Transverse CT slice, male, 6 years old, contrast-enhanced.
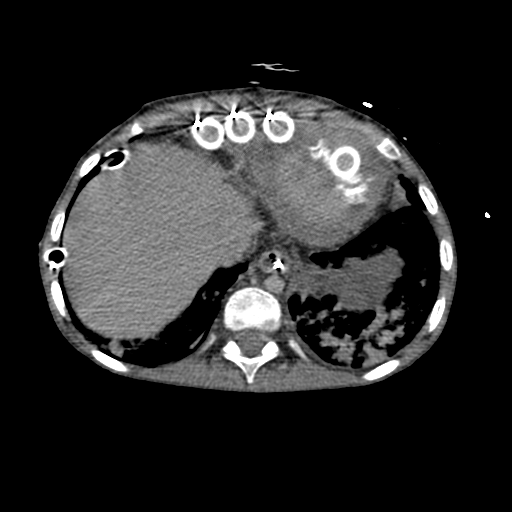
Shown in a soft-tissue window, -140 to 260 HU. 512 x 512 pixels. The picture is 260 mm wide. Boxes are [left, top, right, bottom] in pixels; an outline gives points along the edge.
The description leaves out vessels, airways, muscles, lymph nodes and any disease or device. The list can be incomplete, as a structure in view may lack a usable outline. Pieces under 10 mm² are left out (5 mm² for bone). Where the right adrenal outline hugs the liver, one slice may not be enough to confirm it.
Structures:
- Spinal canal: [236, 329, 263, 354]
- Right lung: outline 238,264 245,264 246,268 226,289 207,331 203,331 189,345 188,354 152,367 125,360 124,356 127,352 135,352 157,342 162,333 180,319 198,294 203,297 207,291 205,285 218,269 227,269
- Left lung: outline 400,176 415,183 437,233 441,267 437,298 421,330 395,355 380,357 360,370 333,367 320,360 297,335 286,302 295,292 305,295 324,286 334,289 346,305 372,310 371,324 375,328 383,323 386,313 381,295 396,268 393,256 355,259 332,271 321,270 311,257 346,241 382,208 397,205 404,197
- Heart: outline 234,111 281,111 325,120 371,146 386,162 388,173 381,199 366,224 352,236 333,245 308,248 296,244 274,214 256,173 229,151 220,139 223,116
- Esophagus: [258, 249, 291, 274]
- Liver: outline 158,142 184,146 205,154 241,181 255,197 265,234 248,258 231,267 219,267 211,273 176,318 159,331 132,339 103,335 82,320 70,300 65,283 68,255 64,244 66,224 76,199 94,177 119,169 133,148
- Bones: [51, 212, 63, 240]; [51, 281, 64, 315]; [80, 154, 99, 175]; [92, 350, 126, 371]; [132, 123, 141, 134]; [204, 335, 215, 349]; outline 230,341 234,342 243,355 246,358 250,359 256,357 266,344 270,341 272,341 276,345 277,351 273,357 259,366 256,374 253,377 253,381 250,382 248,381 246,375 242,371 242,368 224,355 225,352 223,349; [225, 288, 279, 337]; [289, 341, 301, 354]; [364, 360, 398, 379]; [377, 138, 399, 159]; [419, 186, 437, 213]; [429, 298, 445, 330]; [440, 240, 452, 269]
- Skin surface: outline 252,84 323,96 373,117 406,146 443,207 455,247 455,282 444,325 423,354 385,379 353,387 286,392 223,391 161,383 116,373 96,363 66,338 52,315 40,272 41,239 52,210 88,150 149,102 178,94